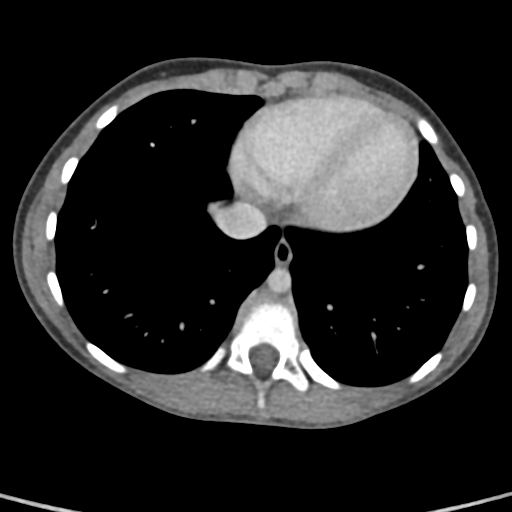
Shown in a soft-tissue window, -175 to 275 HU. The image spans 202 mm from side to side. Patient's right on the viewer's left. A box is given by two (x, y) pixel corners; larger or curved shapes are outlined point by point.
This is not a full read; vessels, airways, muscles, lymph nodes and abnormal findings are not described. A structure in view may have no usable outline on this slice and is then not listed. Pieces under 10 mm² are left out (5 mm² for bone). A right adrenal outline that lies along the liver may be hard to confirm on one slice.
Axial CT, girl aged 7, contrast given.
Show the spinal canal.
At (249, 345)-(278, 372).
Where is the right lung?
Outline (170, 90) (256, 96) (261, 101) (243, 120) (229, 145) (223, 166) (228, 194) (209, 199) (205, 203) (205, 212) (215, 227) (232, 240) (251, 240) (274, 226) (280, 233) (273, 247) (273, 266) (241, 300) (229, 330) (215, 350) (191, 369) (162, 373) (115, 359) (93, 343) (76, 324) (64, 300) (56, 272) (56, 227) (68, 185) (100, 133) (125, 110) (149, 96).
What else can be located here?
Left lung: outline (424, 142) (447, 176) (465, 230) (467, 284) (461, 306) (441, 346) (408, 375) (382, 385) (345, 383) (316, 362) (302, 334) (290, 270) (294, 252) (286, 231) (294, 228) (314, 234) (346, 236) (381, 224) (398, 209) (418, 179) (420, 145)
Heart: outline (326, 95) (350, 96) (382, 106) (402, 118) (415, 137) (416, 164) (407, 189) (388, 213) (369, 225) (345, 230) (330, 229) (279, 217) (245, 197) (230, 173) (235, 142) (253, 116) (280, 102)
Esophagus: (275, 240)-(291, 264)
Skeleton: (46, 212)-(56, 239); (47, 272)-(61, 304); (61, 158)-(77, 183); outline (88, 344) (91, 344) (101, 350) (112, 360) (120, 365) (124, 370) (116, 371) (103, 364) (89, 351) (87, 347); (96, 106)-(116, 128); (204, 349)-(223, 369); outline (264, 304) (280, 305) (289, 312) (292, 318) (294, 337) (298, 344) (295, 361) (307, 382) (304, 390) (298, 389) (287, 379) (276, 379) (272, 376) (280, 360) (280, 352) (267, 341) (261, 341) (248, 349) (250, 373) (236, 370) (228, 364) (232, 354) (233, 341) (242, 331) (245, 322) (255, 309); outline (305, 349) (308, 351) (310, 357) (317, 366) (338, 385) (336, 388) (328, 387) (316, 381) (310, 375) (299, 358) (300, 354); (411, 354)-(440, 381); (419, 120)-(436, 143); (450, 174)-(464, 195); (464, 284)-(475, 310); (466, 225)-(476, 249)
Outer skin contour: outline (176, 58) (225, 58) (265, 65) (314, 60) (355, 64) (402, 83) (437, 115) (477, 179) (497, 240) (497, 289) (491, 316) (479, 343) (454, 373) (432, 389) (366, 419) (327, 429) (294, 429) (204, 421) (169, 413) (99, 377) (56, 342) (34, 314) (16, 274) (12, 236) (22, 195) (52, 145) (91, 104) (131, 74)